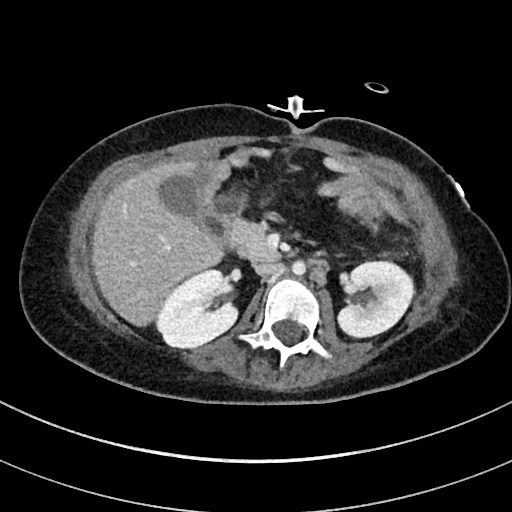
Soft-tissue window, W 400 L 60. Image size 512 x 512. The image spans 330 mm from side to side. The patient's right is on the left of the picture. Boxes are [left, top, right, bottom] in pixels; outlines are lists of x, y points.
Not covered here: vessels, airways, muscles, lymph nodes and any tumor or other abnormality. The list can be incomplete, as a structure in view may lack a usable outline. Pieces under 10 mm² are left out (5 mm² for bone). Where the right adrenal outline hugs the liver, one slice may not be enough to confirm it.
Transverse CT slice, 13-year-old male, contrast given.
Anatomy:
| Label | Position |
|---|---|
| Liver | outline 181,162 193,162 193,171 173,170 163,174 155,185 156,201 169,216 185,220 199,229 220,248 222,255 217,263 181,279 167,293 151,319 144,325 136,325 107,301 98,285 92,247 96,220 106,199 122,181 153,167 |
| Gallbladder | [156, 172, 201, 218] |
| Right kidney | outline 207,270 218,270 223,276 223,281 214,290 213,297 203,304 205,310 210,312 231,305 237,309 236,319 229,328 200,345 172,346 163,339 162,333 156,326 160,309 179,285 |
| Duodenum | outline 232,189 242,190 247,196 247,202 245,207 238,214 228,220 228,243 227,245 221,245 203,231 198,222 198,218 216,197 223,192 |
| Small intestine | outline 243,146 269,148 272,150 272,154 270,157 250,155 247,158 247,163 244,166 231,166 229,169 230,174 220,182 220,186 215,190 212,199 204,207 201,195 201,187 206,179 203,171 204,163 210,160 222,159; [281, 148, 289, 153]; outline 326,157 332,157 357,166 375,180 373,194 384,214 375,235 360,222 358,215 353,216 340,210 336,196 324,196 316,192 316,188 320,184 346,175 326,166 323,162 |
| Pancreas | [229, 218, 280, 262] |
| Left kidney | outline 373,261 390,262 401,268 413,283 413,295 402,315 387,329 370,336 353,336 340,327 337,315 345,307 362,310 370,302 378,299 371,286 354,285 350,279 351,272 357,266 |
| Bones | outline 282,280 291,280 301,284 314,297 317,303 318,320 311,335 327,353 327,356 310,348 306,353 290,354 281,366 281,352 278,349 274,347 265,348 263,345 254,347 241,337 256,334 262,328 268,294 with a hole 282,318 305,324 310,331 309,336 302,342 287,348 274,336 271,330 271,325 |
| Skin surface | outline 219,103 256,108 293,123 299,129 306,129 329,116 357,118 387,128 413,142 455,180 473,210 499,242 510,262 510,314 477,352 449,369 402,387 331,403 227,405 172,399 120,385 60,355 39,337 28,322 18,286 24,241 42,199 84,151 108,135 164,112 |